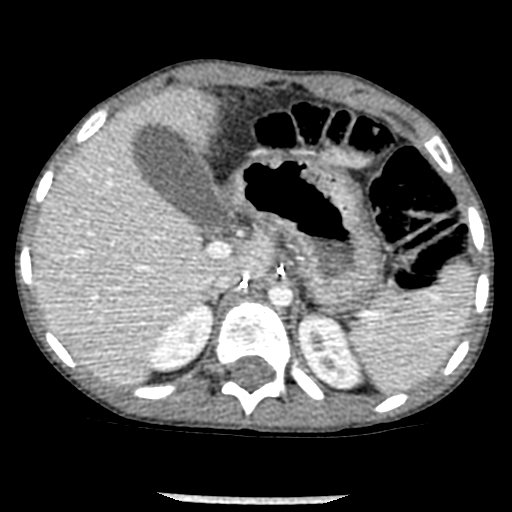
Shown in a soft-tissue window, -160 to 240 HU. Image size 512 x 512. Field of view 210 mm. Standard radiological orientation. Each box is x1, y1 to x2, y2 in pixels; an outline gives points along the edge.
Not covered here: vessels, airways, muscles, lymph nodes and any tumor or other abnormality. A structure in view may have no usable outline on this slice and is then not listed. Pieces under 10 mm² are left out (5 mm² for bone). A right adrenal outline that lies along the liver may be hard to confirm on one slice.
Pediatric CT, axial slice, 6-year-old male, IV and oral contrast given.
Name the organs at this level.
Liver, gallbladder, right kidney, right adrenal, vertebral canal, stomach, large bowel, left kidney, left adrenal, spleen and pancreas.
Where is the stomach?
Outline [260, 155, 297, 156, 329, 162, 338, 167, 354, 186, 380, 251, 377, 285, 361, 307, 335, 313, 317, 306, 307, 294, 306, 259, 293, 235, 267, 219, 246, 217, 234, 204, 231, 195, 234, 172, 245, 161].
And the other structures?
Liver: outline [175, 87, 196, 89, 218, 99, 219, 113, 211, 147, 206, 153, 202, 151, 180, 126, 169, 120, 142, 118, 133, 125, 127, 139, 127, 154, 137, 179, 157, 201, 198, 232, 201, 245, 211, 257, 229, 257, 251, 230, 273, 236, 276, 252, 270, 267, 262, 274, 232, 270, 217, 275, 204, 293, 170, 320, 153, 339, 145, 358, 145, 367, 150, 375, 134, 385, 119, 385, 103, 379, 83, 365, 49, 326, 34, 282, 36, 231, 50, 188, 69, 160, 123, 111]; outline [333, 146, 338, 146, 358, 154, 369, 156, 373, 158, 374, 161, 368, 165, 361, 167, 350, 167, 335, 161, 324, 159, 320, 156, 323, 152]
Gallbladder: outline [148, 120, 165, 122, 177, 128, 197, 149, 213, 183, 233, 211, 232, 223, 225, 231, 216, 235, 202, 232, 141, 180, 132, 161, 131, 139, 136, 127]
Right kidney: outline [198, 305, 207, 306, 212, 315, 211, 329, 201, 350, 189, 362, 178, 367, 166, 370, 151, 368, 148, 365, 148, 359, 161, 332, 184, 312]
Right adrenal: x1=203 y1=289 x2=221 y2=305
Vertebral canal: x1=231 y1=357 x2=269 y2=389
Large bowel: outline [294, 99, 331, 102, 366, 114, 386, 123, 414, 143, 454, 190, 465, 215, 471, 253, 448, 260, 430, 285, 417, 293, 400, 295, 391, 291, 386, 283, 384, 249, 366, 200, 366, 182, 378, 167, 376, 159, 334, 143, 316, 149, 269, 150, 258, 145, 252, 137, 252, 124, 260, 114]
Left kidney: outline [311, 314, 329, 318, 341, 328, 363, 374, 361, 383, 348, 389, 340, 389, 321, 380, 310, 368, 300, 349, 299, 327, 302, 319]
Left adrenal: x1=301 y1=299 x2=309 y2=313
Spleen: outline [459, 257, 466, 260, 471, 268, 474, 288, 457, 341, 440, 363, 418, 382, 395, 391, 378, 389, 354, 351, 349, 338, 351, 331, 396, 312, 426, 292, 443, 270]
Pancreas: x1=370 y1=293 x2=401 y2=313
Bone: x1=20 y1=247 x2=32 y2=283; x1=36 y1=171 x2=52 y2=201; outline [48, 333, 50, 333, 62, 345, 75, 364, 73, 366, 70, 366, 64, 362, 51, 347, 46, 338, 46, 335]; x1=77 y1=111 x2=105 y2=141; x1=135 y1=385 x2=173 y2=399; outline [244, 302, 256, 303, 271, 310, 282, 325, 289, 346, 289, 357, 283, 369, 283, 390, 276, 396, 265, 396, 260, 399, 249, 413, 246, 413, 235, 395, 222, 391, 223, 386, 233, 382, 252, 394, 265, 384, 273, 382, 277, 372, 257, 354, 243, 355, 225, 363, 218, 356, 218, 339, 222, 323, 231, 310]; x1=292 y1=362 x2=323 y2=399; x1=376 y1=394 x2=406 y2=412; x1=425 y1=136 x2=452 y2=171; x1=444 y1=341 x2=468 y2=374; x1=468 y1=207 x2=484 y2=249; x1=475 y1=274 x2=488 y2=312
Body surface (skin): outline [202, 58, 275, 68, 350, 73, 381, 86, 417, 108, 446, 138, 473, 182, 487, 215, 494, 252, 494, 298, 489, 330, 475, 364, 442, 399, 398, 421, 324, 434, 277, 436, 238, 430, 161, 426, 127, 419, 105, 409, 71, 384, 42, 353, 24, 319, 14, 271, 18, 227, 38, 174, 70, 130, 98, 103, 160, 68]